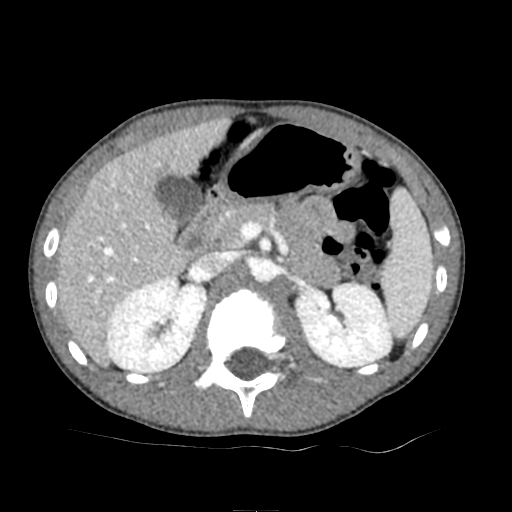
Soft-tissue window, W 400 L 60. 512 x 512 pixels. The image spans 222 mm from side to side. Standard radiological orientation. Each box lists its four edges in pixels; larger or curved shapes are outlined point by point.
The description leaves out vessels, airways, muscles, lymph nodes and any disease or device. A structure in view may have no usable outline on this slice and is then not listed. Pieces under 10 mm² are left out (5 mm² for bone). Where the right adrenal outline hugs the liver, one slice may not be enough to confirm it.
CT, axial slice, 5-year-old male, with intravenous contrast.
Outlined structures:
- Liver: outline (223, 118) (230, 119) (225, 134) (200, 158) (192, 173) (171, 172) (157, 180) (155, 198) (161, 209) (175, 220) (177, 233) (173, 242) (188, 262) (181, 273) (152, 279) (130, 291) (114, 306) (105, 331) (104, 349) (108, 365) (104, 368) (73, 336) (61, 312) (58, 268) (64, 227) (88, 182) (106, 163) (156, 138)
- Right kidney: outline (170, 276) (177, 278) (180, 287) (189, 282) (199, 284) (207, 293) (191, 343) (175, 364) (162, 371) (138, 373) (120, 368) (111, 360) (107, 349) (108, 326) (113, 311) (140, 287)
- Gallbladder: left=156, top=174, right=200, bottom=217
- Duodenum: outline (216, 184) (223, 192) (224, 197) (222, 207) (210, 219) (201, 232) (203, 248) (200, 255) (195, 258) (191, 258) (181, 249) (176, 242) (181, 233) (204, 206) (208, 190)
- Large bowel: left=177, top=216, right=192, bottom=231; outline (240, 117) (251, 124) (257, 124) (260, 126) (252, 130) (245, 137) (226, 162) (218, 180) (206, 189) (203, 199) (204, 202) (201, 207) (203, 197) (202, 190) (190, 177) (196, 172) (203, 157) (224, 139) (231, 123); outline (363, 157) (393, 169) (397, 176) (397, 184) (389, 195) (392, 238) (385, 241) (389, 251) (379, 276) (379, 291) (342, 269) (335, 257) (321, 250) (324, 234) (330, 234) (347, 245) (356, 235) (357, 225) (339, 220) (331, 200) (334, 194) (357, 180)
- Pancreas: outline (266, 203) (272, 204) (268, 222) (266, 224) (253, 219) (242, 221) (239, 224) (239, 234) (244, 242) (241, 247) (234, 249) (222, 248) (204, 252) (204, 230) (214, 217) (224, 208) (224, 204) (245, 205)
- Stomach: outline (280, 122) (302, 124) (352, 145) (359, 159) (357, 177) (351, 183) (330, 191) (313, 190) (244, 203) (230, 201) (220, 184) (225, 167) (236, 154)
- Vertebral canal: left=229, top=348, right=266, bottom=379
- Small bowel: outline (311, 195) (325, 196) (329, 200) (335, 220) (354, 226) (353, 235) (348, 243) (328, 230) (320, 236) (318, 249) (326, 257) (333, 259) (341, 272) (340, 281) (327, 288) (313, 284) (288, 267) (290, 247) (285, 235) (275, 227) (278, 219) (274, 210) (276, 203)
- Left kidney: outline (343, 283) (358, 283) (373, 291) (385, 315) (392, 342) (391, 349) (383, 357) (349, 368) (327, 363) (312, 350) (296, 309) (296, 301) (301, 296) (307, 296) (332, 320) (342, 324) (345, 321) (344, 315) (334, 301) (332, 292)
- Spleen: outline (397, 187) (404, 188) (417, 206) (427, 230) (432, 255) (432, 279) (427, 302) (412, 330) (399, 338) (391, 330) (381, 283) (393, 244) (391, 196)
- Bone: left=44, top=229, right=58, bottom=256; left=45, top=282, right=56, bottom=307; left=68, top=341, right=86, bottom=364; left=126, top=373, right=148, bottom=383; outline (241, 289) (254, 292) (271, 306) (273, 330) (285, 338) (284, 344) (273, 353) (245, 345) (233, 350) (223, 362) (232, 374) (244, 381) (267, 372) (279, 375) (270, 388) (255, 396) (251, 413) (247, 417) (235, 391) (214, 382) (206, 387) (195, 383) (212, 361) (207, 338) (212, 311) (225, 297); left=358, top=364, right=377, bottom=374; left=412, top=323, right=427, bottom=347; left=434, top=227, right=449, bottom=245; left=435, top=267, right=446, bottom=291
- Body surface (skin): outline (194, 99) (301, 100) (356, 114) (392, 134) (415, 152) (440, 181) (457, 213) (464, 244) (464, 277) (459, 304) (443, 341) (422, 370) (407, 384) (323, 431) (299, 437) (202, 438) (178, 436) (146, 427) (108, 411) (84, 394) (58, 366) (38, 328) (29, 292) (29, 252) (40, 211) (53, 187) (82, 154) (125, 120) (150, 108)